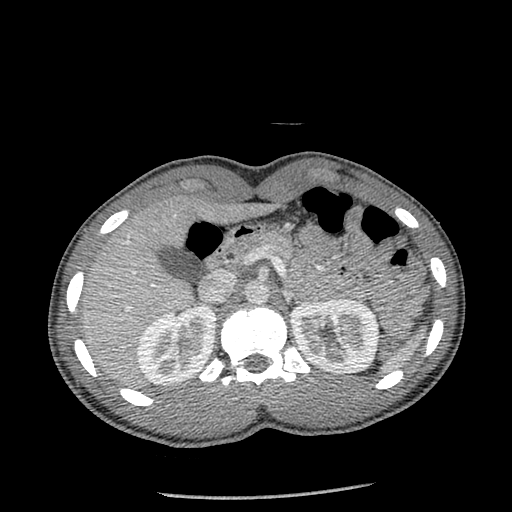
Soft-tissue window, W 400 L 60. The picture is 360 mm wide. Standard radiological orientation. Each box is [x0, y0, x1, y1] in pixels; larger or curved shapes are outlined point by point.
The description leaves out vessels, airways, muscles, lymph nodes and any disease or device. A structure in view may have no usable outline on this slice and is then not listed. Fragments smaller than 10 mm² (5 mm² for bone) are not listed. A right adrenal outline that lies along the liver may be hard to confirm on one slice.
Axial CT image, 15 y, male.
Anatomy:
Vertebral canal: outline 254,354 262,355 267,360 267,366 259,372 253,372 249,370 244,363 249,356
Liver: outline 173,196 228,204 265,203 277,206 267,213 238,222 219,223 195,218 187,228 183,245 162,243 156,247 153,257 160,272 171,280 190,284 193,302 185,308 159,315 140,331 134,358 148,382 140,386 125,386 110,378 88,349 80,313 84,283 96,255 121,225 144,208
Gallbladder: outline 166,245 181,248 198,258 202,263 204,269 202,275 198,279 185,282 175,279 166,274 161,269 156,259 156,252 158,249
Spleen: outline 424,323 427,325 427,331 423,340 414,353 396,369 383,374 378,373 381,366 404,345 413,336 418,328
Pancreas: outline 263,232 278,232 286,236 291,243 293,252 292,257 287,260 276,254 268,247 258,246 250,249 247,252 245,259 242,261 238,261 233,254 234,244 243,238
Duodenum: outline 247,223 261,224 263,226 263,229 261,231 245,235 232,241 227,246 221,263 216,267 207,267 205,265 205,260 220,246 226,234 235,226
Small bowel: outline 355,206 360,206 358,228 373,248 377,250 394,241 399,242 387,254 388,266 404,270 409,267 412,254 424,267 424,281 429,288 422,312 407,335 387,331 365,299 340,296 305,300 284,281 299,252 299,234 303,231 310,241 337,241 346,234 347,214
Large bowel: outline 195,221 213,223 224,228 224,234 220,243 209,254 204,257 200,257 194,254 189,251 185,246 188,233 192,224; outline 313,185 335,188 351,196 352,204 344,215 345,230 340,236 329,240 318,238 308,239 306,237 305,229 308,219 299,205 298,197 304,190; outline 366,204 373,204 387,211 399,222 401,226 401,231 397,236 388,240 379,247 375,246 366,237 361,229 361,215; outline 384,333 405,336 402,343 383,361 379,362 378,354 380,348 380,341 382,334; outline 397,247 405,247 409,250 409,258 407,265 405,267 393,266 389,263 390,255 393,250
Left adrenal: [281, 289, 296, 303]
Right kidney: outline 199,305 210,307 215,314 215,339 207,362 195,376 183,383 162,385 151,382 142,373 137,360 138,342 143,332 167,313 176,314
Left kidney: outline 334,299 361,302 375,316 379,332 377,349 372,362 365,369 349,373 325,372 313,366 298,347 291,325 291,312 302,304
Bone: outline 78,273 80,273 83,276 83,283 79,298 74,310 72,311 68,307 66,294 71,279; outline 77,340 80,340 84,344 95,368 95,375 91,374 78,359 74,349 74,345; outline 121,211 126,212 127,215 125,219 111,231 104,233 102,232 101,229 105,221 115,213; outline 123,388 128,388 140,392 148,397 151,400 151,402 148,405 133,404 122,396 120,392; outline 214,360 219,361 222,365 219,374 212,381 203,381 200,378 200,374; outline 260,308 272,310 284,321 285,342 280,352 283,353 291,347 295,348 309,367 306,373 297,372 292,381 286,381 281,376 266,378 259,383 239,381 236,378 240,366 251,373 258,374 271,364 271,360 255,352 244,357 241,363 234,363 222,346 221,330 224,323 238,311; [222, 376, 230, 384]; outline 396,370 399,370 402,373 402,377 398,382 385,389 380,389 377,387 378,382 382,378; outline 399,208 407,211 413,216 417,222 417,224 414,227 410,227 405,224 397,216 396,210; outline 437,320 440,321 443,325 441,338 435,348 430,353 427,353 426,345 428,337 434,323; outline 433,258 437,258 443,264 445,270 444,285 441,285 432,273 430,261
Body surface (skin): outline 297,152 332,154 373,170 421,203 446,233 461,268 465,318 457,350 439,380 402,411 367,427 332,435 298,435 278,429 262,429 231,443 209,447 169,447 119,430 95,415 64,381 52,356 48,338 48,310 56,271 68,244 83,222 132,181 173,160 220,156 259,165